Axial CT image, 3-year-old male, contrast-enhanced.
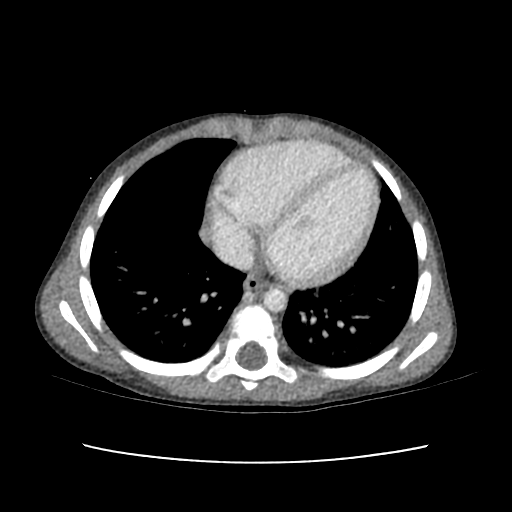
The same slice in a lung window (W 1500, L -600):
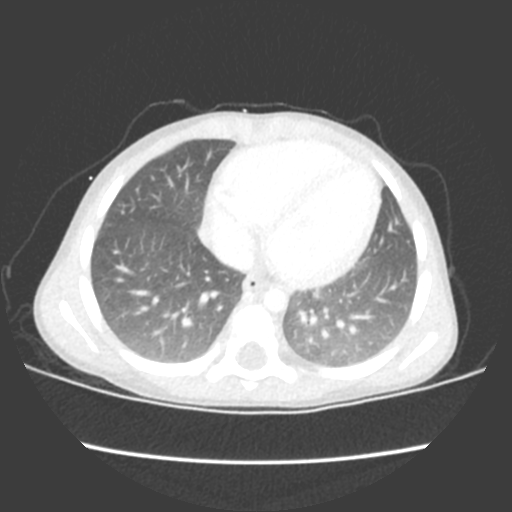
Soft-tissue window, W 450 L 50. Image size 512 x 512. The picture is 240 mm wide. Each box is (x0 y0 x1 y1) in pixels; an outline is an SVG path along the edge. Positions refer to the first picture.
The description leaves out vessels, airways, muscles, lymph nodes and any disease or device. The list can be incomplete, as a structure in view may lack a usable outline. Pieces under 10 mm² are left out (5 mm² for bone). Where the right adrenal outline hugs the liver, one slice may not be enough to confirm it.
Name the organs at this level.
Right lung, heart, spinal canal, esophagus and left lung.
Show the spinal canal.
At (236 342 266 370).
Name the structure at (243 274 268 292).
Esophagus.
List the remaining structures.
Right lung: outline M195 138L234 142L209 183L197 235L218 260L242 273L244 278L241 296L210 346L186 361H161L128 347L107 324L92 287L90 259L98 230L125 183L151 159Z
Heart: outline M293 137L328 140L356 156L373 172L379 194L369 235L356 260L335 278L311 287H293L260 271L238 269L212 251L200 234L208 191L222 162L251 144Z
Left lung: outline M384 185L397 201L415 245L417 278L407 318L397 334L372 355L342 365L306 359L291 347L284 335L282 322L290 298L296 292L308 290L316 297L323 287L354 267L370 239Z with a hole M311 309L318 320L314 326L306 327L300 322L298 313L302 310L308 314Z
Bones: outline M62 301L67 303L76 321L96 347V351H94L88 345L85 338L63 317L59 308V304Z; (79 226 93 267); outline M82 276L88 281L97 303L100 314L99 329L93 324L90 319L81 299L79 291V281Z; (97 176 123 216); outline M217 344L219 346L218 353L213 357L204 369L199 373L193 375L188 374L180 376H165L142 371L134 367L120 353L122 350H124L153 362L177 364L186 363L201 358L211 351Z; outline M247 306H260L269 315L274 328L273 336L277 343V356L283 364L294 370L296 374L292 382L275 375H268L253 380L256 386L246 389L242 381L250 382L251 380L234 373L223 375L215 381H210L206 376L210 369L225 356L228 341L238 336L233 331L234 319Z with a hole M252 339L264 347L267 355L266 364L254 371L244 369L235 360L238 348Z; outline M396 347V352L382 366L370 374L362 377L354 379H338L323 374L324 369L344 368L357 365L366 362Z; outline M373 161H376L382 165L395 180L400 191L401 196L399 199L376 169L373 164Z; outline M430 332H434L437 335V338L434 343L405 367L400 368V365L403 361Z; outline M425 271H427L431 276L430 292L428 294L427 301L421 315L418 319L413 321L411 316L416 289L419 278Z; (413 221 426 259)
Skin surface: outline M218 113H297L322 118L363 136L404 172L421 196L433 222L455 316L453 348L435 373L408 387L319 405H199L129 391L72 365L51 347L36 319L38 291L95 180L116 158L147 136L179 122Z